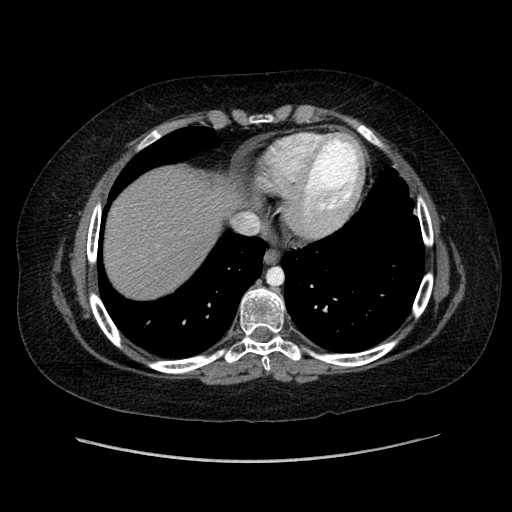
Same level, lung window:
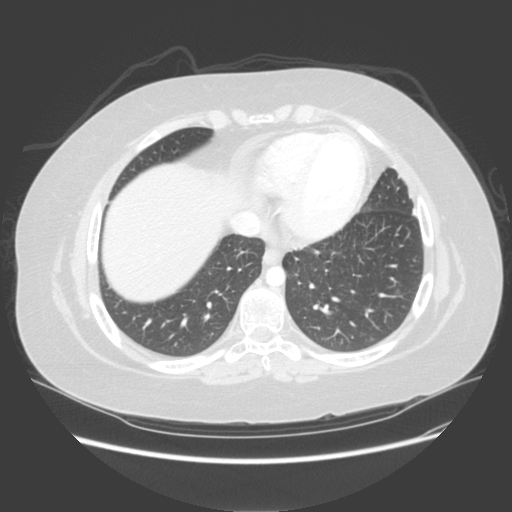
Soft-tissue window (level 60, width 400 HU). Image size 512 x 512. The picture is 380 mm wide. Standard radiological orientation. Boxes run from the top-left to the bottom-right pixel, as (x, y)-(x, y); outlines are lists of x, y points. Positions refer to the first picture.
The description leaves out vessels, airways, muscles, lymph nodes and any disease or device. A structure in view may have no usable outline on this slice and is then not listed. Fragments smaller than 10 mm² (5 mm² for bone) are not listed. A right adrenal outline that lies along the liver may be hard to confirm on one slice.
Pediatric CT, axial slice, girl, 13 years old, IV and oral contrast given.
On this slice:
Right lung at outline (227, 234) (260, 238) (265, 250) (259, 276) (243, 292) (232, 319) (215, 342) (193, 355) (174, 357) (143, 347) (118, 327) (100, 294) (100, 269) (110, 287) (126, 300) (154, 302) (183, 286); outline (190, 126) (202, 126) (211, 129) (214, 133) (211, 141) (183, 159) (172, 163) (162, 163) (140, 173) (110, 199) (110, 193) (116, 179) (125, 166) (138, 153) (171, 132). The liver is at outline (177, 163) (225, 170) (232, 177) (235, 189) (233, 211) (206, 256) (175, 289) (152, 300) (127, 297) (113, 286) (104, 266) (104, 234) (110, 207) (139, 176) (153, 168). Heart at outline (331, 132) (349, 134) (363, 152) (365, 178) (351, 215) (335, 231) (300, 248) (281, 247) (268, 241) (262, 234) (251, 199) (252, 175) (258, 159) (269, 146) (282, 138) (299, 133). The vertebral canal is at (253, 326)-(270, 341). Esophagus: (264, 249)-(278, 264). The left lung is at outline (387, 166) (407, 186) (413, 203) (411, 213) (419, 223) (423, 244) (421, 280) (409, 312) (394, 331) (364, 349) (333, 351) (305, 335) (292, 319) (284, 298) (286, 273) (282, 259) (287, 252) (300, 250) (340, 230) (360, 209). The bone is at (87, 205)-(100, 261); outline (92, 295) (96, 296) (100, 300) (108, 316) (115, 326) (119, 337) (119, 345) (115, 344) (105, 334) (99, 325) (90, 303) (90, 298); outline (154, 131) (159, 134) (159, 137) (142, 148) (138, 149) (138, 145) (150, 132); outline (219, 351) (222, 351) (222, 354) (219, 357) (199, 367) (196, 367) (185, 372) (163, 372) (151, 366) (151, 364) (155, 364) (162, 361) (183, 360) (199, 356) (207, 359); outline (278, 336) (282, 340) (287, 340) (298, 348) (300, 356) (299, 359) (295, 360) (278, 350) (271, 351) (266, 354) (266, 357) (269, 360) (269, 369) (266, 369) (262, 364) (262, 359) (264, 356) (262, 354) (258, 354) (252, 351) (246, 352) (237, 359) (230, 362) (227, 361) (225, 358) (227, 349) (241, 338) (247, 337) (255, 342) (267, 343); (240, 289)-(285, 334); (248, 114)-(274, 123); outline (392, 342) (394, 343) (393, 345) (384, 354) (367, 363) (360, 365) (338, 365) (314, 357) (308, 352) (311, 351) (319, 356) (335, 354) (356, 354) (372, 350) (374, 348); outline (360, 126) (363, 126) (374, 134) (378, 138) (379, 143) (375, 144) (369, 141) (358, 130); outline (428, 274) (430, 274) (432, 278) (431, 291) (425, 307) (417, 316) (413, 309) (414, 301) (420, 289) (422, 281); outline (419, 199) (421, 199) (425, 205) (430, 218) (431, 230) (433, 235) (432, 242) (430, 244) (424, 241) (422, 234) (421, 222) (418, 216). The body surface (skin) is at outline (304, 69) (357, 74) (404, 95) (446, 135) (477, 181) (497, 238) (501, 290) (489, 339) (473, 366) (452, 384) (434, 393) (345, 413) (254, 424) (227, 420) (187, 421) (124, 413) (75, 397) (50, 381) (29, 356) (18, 326) (16, 234) (28, 193) (52, 156) (92, 117) (145, 86) (192, 76).